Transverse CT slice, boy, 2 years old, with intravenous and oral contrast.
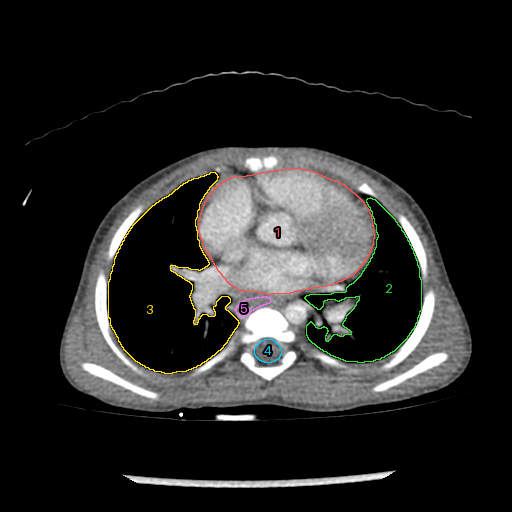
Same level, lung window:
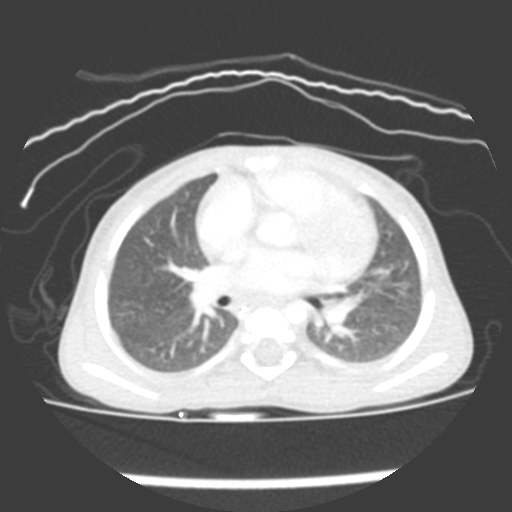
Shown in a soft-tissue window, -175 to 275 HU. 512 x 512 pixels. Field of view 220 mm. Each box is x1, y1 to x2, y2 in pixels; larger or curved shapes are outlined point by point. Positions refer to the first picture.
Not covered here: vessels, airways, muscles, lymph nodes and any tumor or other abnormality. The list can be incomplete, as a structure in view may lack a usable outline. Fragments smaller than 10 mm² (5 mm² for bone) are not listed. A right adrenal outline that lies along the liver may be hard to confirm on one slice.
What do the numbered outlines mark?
1: heart
2: left lung
3: right lung
4: vertebral canal
5: esophagus
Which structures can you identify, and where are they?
- Vertebral canal: x1=254 y1=339 x2=281 y2=362
- Right lung: outline [210, 172, 215, 172, 218, 177, 201, 200, 195, 220, 199, 245, 209, 264, 200, 270, 174, 265, 170, 269, 192, 284, 189, 296, 195, 309, 195, 324, 202, 314, 215, 314, 213, 306, 221, 296, 230, 298, 225, 308, 239, 323, 223, 347, 200, 365, 172, 373, 154, 371, 135, 361, 123, 349, 110, 325, 108, 281, 114, 258, 132, 225, 152, 205, 188, 180]
- Left lung: outline [370, 197, 395, 219, 413, 249, 421, 279, 421, 310, 414, 328, 394, 351, 373, 361, 345, 361, 312, 343, 306, 335, 306, 325, 311, 321, 318, 328, 326, 327, 327, 341, 333, 334, 350, 334, 342, 323, 359, 297, 346, 297, 339, 301, 328, 299, 320, 309, 304, 297, 344, 292, 361, 274, 374, 252, 378, 236, 366, 202]
- Heart: outline [290, 168, 310, 170, 340, 182, 364, 202, 371, 214, 374, 231, 369, 255, 353, 275, 331, 285, 273, 294, 237, 289, 226, 281, 204, 249, 198, 232, 204, 202, 216, 186, 231, 177]
- Esophagus: x1=235 y1=296 x2=270 y2=316
- Bone: outline [85, 363, 100, 366, 127, 382, 154, 393, 156, 396, 148, 397, 142, 395, 112, 381, 94, 375, 83, 367]; outline [100, 275, 102, 275, 105, 280, 105, 307, 109, 337, 120, 353, 135, 369, 124, 362, 117, 355, 105, 339, 100, 328, 95, 308, 95, 290]; outline [138, 208, 140, 210, 139, 213, 125, 232, 114, 253, 110, 256, 110, 245, 116, 232, 124, 221]; outline [230, 343, 232, 344, 233, 348, 229, 352, 207, 369, 199, 372, 197, 371, 198, 368, 201, 368, 206, 363, 221, 354, 230, 345]; outline [288, 352, 293, 352, 295, 354, 295, 358, 286, 368, 270, 379, 267, 379, 256, 373, 241, 360, 242, 355, 248, 353, 253, 358, 254, 365, 256, 367, 276, 367, 282, 364, 282, 360]; x1=242 y1=308 x2=293 y2=342; x1=246 y1=157 x2=276 y2=170; x1=318 y1=354 x2=339 y2=365; x1=359 y1=184 x2=371 y2=193; outline [438, 353, 444, 353, 446, 357, 437, 365, 432, 366, 411, 377, 408, 377, 386, 389, 380, 391, 374, 389, 380, 384, 392, 380, 407, 372, 429, 356]; outline [430, 292, 433, 294, 434, 297, 433, 311, 429, 323, 420, 340, 402, 360, 390, 367, 385, 367, 396, 356, 413, 333, 418, 324, 425, 298]; outline [402, 216, 413, 228, 422, 245, 425, 254, 425, 273, 422, 270, 420, 261, 412, 243, 400, 221, 400, 218]
- Body surface (skin): outline [230, 146, 307, 146, 332, 152, 382, 174, 415, 201, 429, 223, 469, 330, 471, 344, 467, 362, 448, 385, 405, 401, 345, 411, 301, 411, 284, 405, 246, 404, 184, 406, 156, 412, 109, 405, 83, 393, 68, 380, 60, 359, 62, 336, 86, 255, 106, 215, 135, 186, 163, 168, 200, 152]